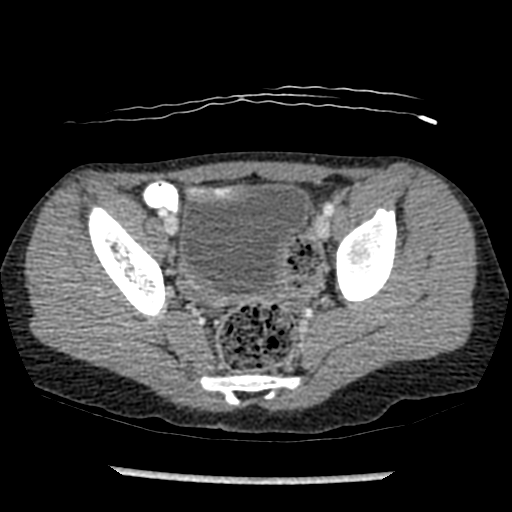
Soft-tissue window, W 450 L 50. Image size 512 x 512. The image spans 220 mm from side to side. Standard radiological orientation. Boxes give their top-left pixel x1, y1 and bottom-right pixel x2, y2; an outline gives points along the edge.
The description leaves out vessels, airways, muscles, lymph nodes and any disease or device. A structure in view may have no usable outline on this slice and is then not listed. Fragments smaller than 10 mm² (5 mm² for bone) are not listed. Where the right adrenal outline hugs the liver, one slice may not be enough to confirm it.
Axial CT image, 4 y, girl, IV and oral contrast given.
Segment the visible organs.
| Label | Position |
|---|---|
| Small intestine | x1=144 y1=180 x2=178 y2=211 |
| Urinary bladder | outline [259, 185, 291, 185, 307, 196, 303, 221, 285, 241, 281, 251, 276, 289, 236, 294, 204, 287, 193, 278, 182, 254, 183, 218, 187, 206, 194, 198] |
| Rectum | outline [264, 300, 283, 305, 293, 316, 299, 335, 296, 354, 290, 365, 282, 371, 230, 374, 222, 368, 216, 357, 214, 329, 231, 309, 246, 302] |
| Large intestine | outline [300, 230, 311, 230, 320, 236, 330, 265, 327, 280, 317, 297, 303, 305, 288, 303, 282, 300, 278, 294, 286, 246] |
| Skeleton | outline [98, 207, 105, 210, 158, 265, 166, 293, 159, 313, 149, 315, 139, 311, 101, 264, 89, 232, 90, 216, 94, 208]; outline [244, 375, 299, 378, 299, 383, 293, 388, 279, 386, 254, 391, 233, 389, 231, 392, 238, 402, 236, 404, 231, 404, 226, 400, 226, 396, 223, 392, 219, 390, 205, 389, 200, 382, 203, 377, 224, 378]; outline [379, 208, 394, 213, 396, 236, 390, 274, 375, 294, 359, 302, 352, 301, 343, 295, 339, 287, 336, 254, 343, 239, 371, 219] |
| Outer skin contour | outline [242, 151, 397, 156, 420, 162, 456, 185, 479, 213, 510, 288, 510, 301, 495, 344, 477, 380, 458, 393, 401, 403, 362, 425, 314, 434, 242, 434, 187, 428, 124, 417, 43, 389, 31, 376, 16, 344, 1, 303, 0, 272, 1, 255, 40, 198, 65, 174, 86, 164, 151, 162] |